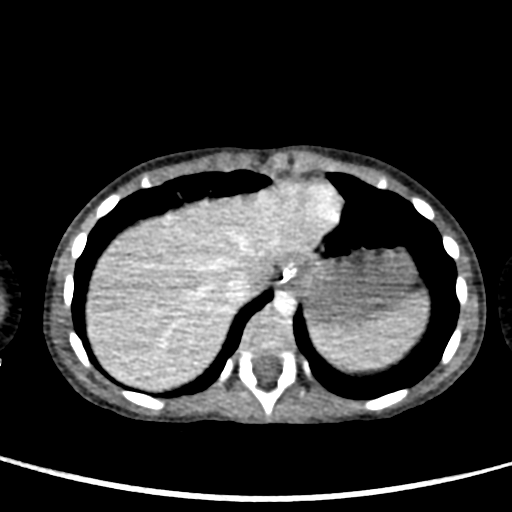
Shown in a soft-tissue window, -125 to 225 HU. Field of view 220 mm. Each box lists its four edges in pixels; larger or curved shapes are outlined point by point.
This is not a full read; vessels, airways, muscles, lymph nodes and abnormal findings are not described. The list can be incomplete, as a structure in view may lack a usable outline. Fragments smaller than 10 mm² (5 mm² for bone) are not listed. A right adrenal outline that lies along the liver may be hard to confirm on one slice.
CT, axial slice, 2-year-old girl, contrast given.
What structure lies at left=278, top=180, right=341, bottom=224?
Heart.
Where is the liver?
Outline (267, 189) (272, 190) (293, 212) (331, 227) (310, 250) (279, 255) (271, 261) (261, 289) (234, 310) (217, 350) (191, 379) (168, 389) (146, 391) (130, 387) (112, 376) (96, 356) (85, 323) (90, 278) (110, 243) (129, 225) (170, 210) (205, 199) (229, 198).
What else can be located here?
Spinal canal: left=253, top=356, right=281, bottom=386
Right lung: outline (233, 172) (250, 172) (256, 176) (263, 176) (266, 182) (252, 191) (240, 187) (232, 193) (210, 187) (202, 195) (190, 199) (187, 197) (190, 193) (188, 189) (183, 192) (176, 189) (165, 195) (167, 205) (162, 211) (134, 217) (108, 239) (93, 260) (85, 280) (79, 314) (81, 327) (78, 330) (72, 314) (76, 263) (96, 225) (123, 200) (141, 190) (159, 188) (167, 182) (185, 176); outline (264, 295) (268, 295) (268, 299) (245, 320) (241, 329) (241, 334) (239, 336) (237, 346) (225, 358) (225, 362) (218, 375) (208, 385) (200, 389) (186, 390) (185, 389) (189, 386) (195, 384) (203, 376) (205, 376) (207, 372) (216, 363) (230, 337) (230, 332) (238, 315) (249, 304) (255, 302)
Esophagus: left=272, top=261, right=298, bottom=285
Spleen: outline (419, 290) (425, 290) (428, 298) (427, 320) (423, 330) (399, 358) (387, 365) (363, 371) (340, 370) (319, 352) (310, 337) (308, 323) (367, 322) (382, 316)
Stomach: outline (353, 224) (374, 226) (397, 236) (419, 262) (426, 281) (370, 319) (307, 321) (302, 306) (290, 290) (290, 284) (325, 241)
Skeleton: left=63, top=275, right=73, bottom=305; left=70, top=333, right=88, bottom=365; left=71, top=233, right=86, bottom=257; left=97, top=195, right=118, bottom=217; left=123, top=391, right=162, bottom=409; left=221, top=360, right=232, bottom=379; outline (242, 352) (249, 352) (251, 354) (251, 370) (256, 379) (254, 387) (267, 394) (273, 392) (278, 387) (278, 380) (283, 371) (284, 363) (284, 358) (282, 354) (284, 352) (289, 352) (293, 356) (295, 368) (294, 379) (282, 390) (273, 403) (271, 411) (269, 413) (266, 412) (261, 402) (242, 381) (239, 375) (240, 359) (242, 356); left=366, top=390, right=406, bottom=409; left=413, top=198, right=433, bottom=218; left=443, top=236, right=458, bottom=258; left=443, top=330, right=460, bottom=362; left=456, top=277, right=466, bottom=303
Outer skin contour: left=1, top=257, right=25, bottom=348; outline (292, 144) (348, 150) (399, 169) (424, 187) (449, 212) (488, 274) (496, 273) (510, 261) (510, 343) (499, 334) (490, 333) (470, 365) (453, 383) (411, 409) (383, 419) (335, 425) (290, 427) (141, 421) (104, 409) (78, 393) (50, 355) (42, 332) (39, 307) (54, 254) (79, 213) (114, 180) (154, 158) (209, 147)